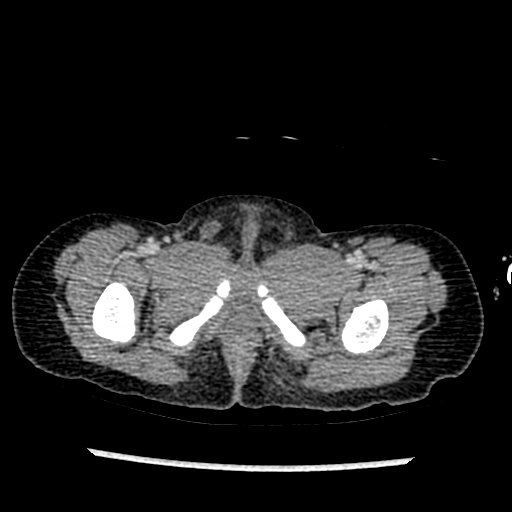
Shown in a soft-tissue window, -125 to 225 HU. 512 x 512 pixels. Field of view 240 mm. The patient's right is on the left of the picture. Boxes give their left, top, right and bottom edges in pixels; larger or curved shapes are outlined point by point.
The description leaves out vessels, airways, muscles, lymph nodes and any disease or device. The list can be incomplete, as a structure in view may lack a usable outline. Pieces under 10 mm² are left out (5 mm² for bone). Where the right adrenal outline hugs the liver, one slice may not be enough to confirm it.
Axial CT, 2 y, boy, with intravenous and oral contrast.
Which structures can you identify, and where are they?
[{"structure": "right proximal femur", "location": ["left=93, top=283, right=134, bottom=338"], "area": "4.2 cm²"},
{"structure": "left proximal femur", "location": ["left=343, top=300, right=387, bottom=351"], "area": "4.0 cm²"},
{"structure": "other bones", "location": ["outline (224, 281) (228, 283) (229, 289) (228, 294) (225, 297) (220, 298) (222, 304) (219, 307) (219, 309) (197, 329) (190, 341) (184, 345) (175, 344) (170, 339) (170, 336) (174, 330) (184, 322) (199, 315) (211, 298) (218, 294) (216, 290) (218, 286)", "left=260, top=288, right=266, bottom=294", "outline (268, 297) (272, 298) (276, 302) (282, 312) (303, 335) (304, 341) (301, 345) (294, 345) (290, 343) (284, 337) (280, 328) (265, 312) (262, 306) (262, 302)"]},
{"structure": "skin surface", "location": ["outline (229, 194) (263, 195) (289, 202) (308, 214) (323, 233) (331, 229) (407, 223) (430, 228) (448, 238) (465, 259) (482, 304) (482, 336) (469, 364) (457, 375) (440, 379) (429, 393) (411, 403) (389, 405) (380, 402) (358, 411) (324, 412) (242, 408) (237, 403) (223, 410) (177, 407) (56, 377) (28, 360) (14, 332) (12, 292) (25, 259) (48, 233) (68, 220) (90, 213) (116, 213) (171, 223) (178, 221) (194, 205)"]}]